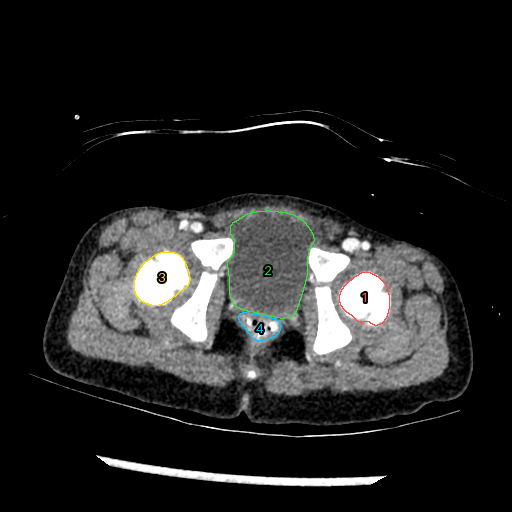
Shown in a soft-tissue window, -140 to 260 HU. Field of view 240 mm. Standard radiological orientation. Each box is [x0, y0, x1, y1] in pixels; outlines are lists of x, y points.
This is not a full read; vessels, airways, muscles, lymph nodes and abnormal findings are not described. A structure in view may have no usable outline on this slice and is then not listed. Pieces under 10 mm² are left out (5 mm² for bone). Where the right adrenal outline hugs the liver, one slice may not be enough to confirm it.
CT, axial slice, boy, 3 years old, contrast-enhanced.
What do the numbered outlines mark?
1: left femoral head
2: urinary bladder
3: right femoral head
4: rectum
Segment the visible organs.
Right femoral head: [134, 252, 190, 305]
Urinary bladder: outline 266,210 297,216 306,223 314,238 307,257 307,276 299,304 291,316 284,318 240,309 233,304 229,294 227,261 234,251 230,225 247,213
Rectum: [238, 312, 281, 341]
Left femoral head: [339, 271, 389, 325]
Other bones: outline 203,272 216,274 217,279 204,312 203,326 205,338 200,341 195,341 176,327 171,322 171,317 174,311 192,296; [191, 238, 232, 270]; [309, 247, 349, 282]; outline 324,286 327,286 330,289 334,308 341,321 349,329 352,338 347,344 340,348 327,353 318,354 314,350 319,338 315,289 317,287
Outer skin contour: outline 240,194 281,194 317,202 435,256 455,281 468,321 472,368 464,389 447,401 382,421 338,427 275,426 242,419 214,419 151,405 72,381 50,366 43,345 48,315 78,243 96,222 127,208 190,208